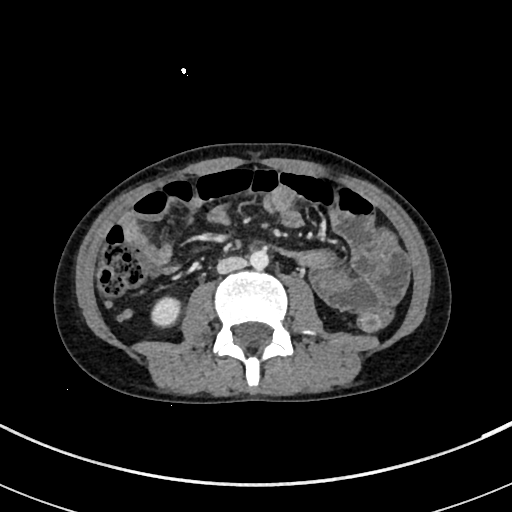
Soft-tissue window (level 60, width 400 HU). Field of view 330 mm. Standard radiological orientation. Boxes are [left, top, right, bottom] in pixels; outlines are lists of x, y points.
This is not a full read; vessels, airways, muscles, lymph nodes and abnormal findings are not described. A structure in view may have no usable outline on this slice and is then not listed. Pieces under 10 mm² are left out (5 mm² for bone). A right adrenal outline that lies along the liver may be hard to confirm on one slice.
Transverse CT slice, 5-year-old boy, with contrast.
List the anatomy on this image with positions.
Small intestine: outline 229,168 268,168 316,176 350,188 370,201 375,207 375,224 385,226 397,235 399,246 410,261 409,281 402,299 395,306 385,303 359,312 327,304 312,286 304,266 269,246 253,242 258,240 298,252 328,247 344,261 350,259 348,243 332,230 329,213 324,206 296,197 293,206 304,224 288,227 281,222 279,212 272,213 264,208 264,197 260,193 237,193 209,201 194,213 190,224 187,223 189,209 177,201 170,205 170,211 162,219 152,222 141,219 139,222 145,235 157,248 163,240 171,245 173,252 168,263 183,265 169,275 151,278 143,253 127,241 126,230 119,219 136,201 168,182 178,179 193,181 200,175; [191, 246, 210, 253]; [206, 201, 232, 225]. Large intestine at outline 114,223 122,226 125,242 142,254 147,268 143,284 128,289 120,297 103,295 96,286 96,268 100,248 107,231; [104, 300, 113, 308]; [116, 309, 132, 321]; [356, 305, 394, 332]. Right kidney at [151, 297, 180, 325]. Bones at outline 243,272 265,274 276,279 283,288 287,302 280,322 289,335 292,348 289,355 263,358 266,347 272,342 274,331 265,322 248,320 235,323 229,328 232,342 240,348 244,358 246,360 254,357 259,362 256,385 248,384 246,365 242,360 227,354 219,355 213,350 223,326 215,304 217,289 231,274. The skin surface is at outline 237,142 301,144 343,156 384,181 423,218 445,258 451,306 441,341 417,369 389,385 331,399 176,403 146,399 112,389 93,378 73,359 56,324 54,283 64,248 79,222 106,194 143,168 193,148.